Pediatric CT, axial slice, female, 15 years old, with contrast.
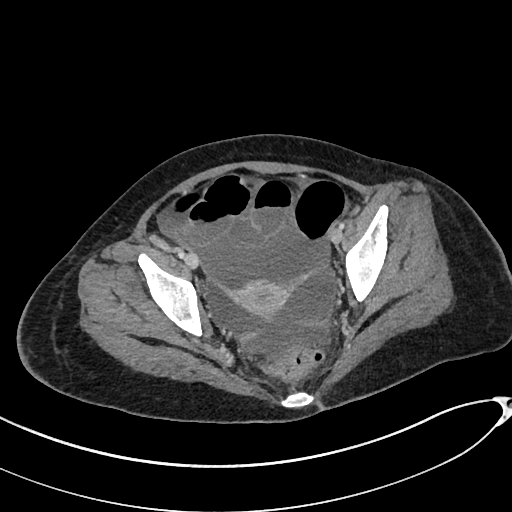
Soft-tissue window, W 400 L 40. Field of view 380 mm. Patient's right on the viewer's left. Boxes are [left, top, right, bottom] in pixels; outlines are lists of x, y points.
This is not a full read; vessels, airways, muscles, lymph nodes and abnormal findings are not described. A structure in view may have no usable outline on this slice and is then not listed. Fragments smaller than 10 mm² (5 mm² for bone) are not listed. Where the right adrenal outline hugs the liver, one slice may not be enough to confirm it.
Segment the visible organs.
- Small intestine: outline 225,173 248,174 263,180 281,178 291,186 293,198 287,222 273,239 257,249 243,249 219,237 197,249 187,249 160,232 156,216 162,208 190,188; 44.1 cm²
- Uterus and cervix: [238, 279, 288, 320]; 8.8 cm²
- Rectum: [262, 343, 324, 383]; 9.3 cm²
- Large intestine: outline 315,178 331,178 338,181 345,190 347,206 322,238 310,240 303,236 297,228 293,218 293,207 300,192; 13.8 cm²
- Bones: outline 142,253 165,272 191,283 197,297 201,335 198,336 180,327 157,304 150,293 145,274 138,263 138,257; [282, 393, 312, 407]; outline 383,205 387,207 387,248 385,257 373,286 368,294 359,301 352,289 347,274 345,258 347,253 363,236 377,211
- Skin surface: outline 259,134 293,135 329,142 365,156 420,170 459,194 487,227 510,264 510,343 494,351 440,363 369,397 288,423 204,423 141,417 68,397 35,378 18,353 16,336 22,312 44,277 87,229 134,183 169,158 203,144